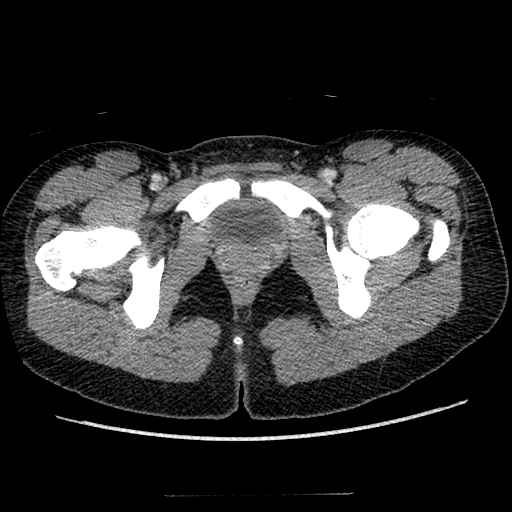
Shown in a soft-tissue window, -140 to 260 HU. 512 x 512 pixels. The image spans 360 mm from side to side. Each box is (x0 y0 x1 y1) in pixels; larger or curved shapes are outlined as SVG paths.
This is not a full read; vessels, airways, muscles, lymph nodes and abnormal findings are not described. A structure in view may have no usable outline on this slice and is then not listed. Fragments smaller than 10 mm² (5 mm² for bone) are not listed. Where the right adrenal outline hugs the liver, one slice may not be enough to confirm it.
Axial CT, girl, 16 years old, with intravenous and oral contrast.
Anatomy:
[{"structure": "urinary bladder", "location": ["outline M244 198L267 200L280 211L287 227V238L284 242L269 246L233 244L218 241L210 235L208 218L211 213L224 202Z"], "area": "15.8 cm²"},
{"structure": "rectum", "location": ["(231 264 258 289)"], "area": "2.7 cm²"},
{"structure": "right proximal femur", "location": ["outline M100 228H115L131 234L134 238L133 245L123 256L105 265L76 266L69 273L75 281L70 289L62 290L50 285L36 263L40 248L64 232H90Z"], "area": "18.0 cm²"},
{"structure": "left proximal femur", "location": ["outline M372 205L396 208L406 212L414 219L416 223L415 231L396 251L385 255L369 256L357 252L352 247L348 237L350 221L362 208Z", "(429 220 448 260)"], "area": "16.2 cm²"},
{"structure": "other bones", "location": ["(72 267 82 273)", "(124 254 163 328)", "(131 231 140 245)", "outline M227 179H231L239 185L238 196L231 197L218 204L202 220L195 221L187 211L178 207L180 202L187 195L201 185Z", "(235 338 240 343)", "outline M275 180L288 182L307 192L316 199L327 214L325 215L308 206L305 207L298 216L290 217L270 199L261 195H257L252 191V185L255 182H269Z", "outline M329 228L331 230L333 245L338 251L349 243L357 253L370 258L369 267L364 276V285L370 295V303L359 317H353L346 313L338 304V284L327 251V230Z"]},
{"structure": "skin surface", "location": ["outline M377 129L406 130L434 137L468 161L489 197L510 270V294L495 324L434 372L392 395L320 417L263 420L240 410L223 419L182 420L141 415L96 403L41 378L24 362L1 295V216L21 183L47 159L74 146L110 140L167 152L224 136L259 134L321 144L355 132Z"]}]